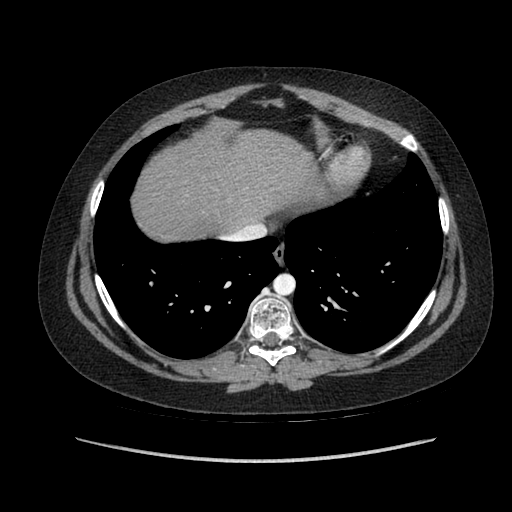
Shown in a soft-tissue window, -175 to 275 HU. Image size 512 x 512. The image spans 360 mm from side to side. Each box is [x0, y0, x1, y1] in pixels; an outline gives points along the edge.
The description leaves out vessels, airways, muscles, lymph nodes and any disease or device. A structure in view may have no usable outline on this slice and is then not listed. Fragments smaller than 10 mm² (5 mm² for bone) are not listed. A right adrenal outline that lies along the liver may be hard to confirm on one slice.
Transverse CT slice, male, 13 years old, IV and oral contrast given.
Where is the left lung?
Outline 410,153 425,168 437,198 441,257 435,280 396,335 366,351 340,351 313,337 296,314 296,278 284,260 286,229 301,216 345,200 372,198 404,169 with a hole 328,295 348,311 335,310 325,299 with a hole 320,303 328,306 326,312 319,305.
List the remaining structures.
- Vertebral canal: outline 271,331 279,336 282,340 282,344 275,348 269,348 262,343 262,339 264,336
- Right lung: outline 169,126 175,128 147,153 127,199 138,230 148,240 163,246 205,240 250,242 268,236 277,240 271,255 279,270 249,302 234,335 213,351 189,359 162,353 132,329 104,284 94,253 96,213 110,174 133,146 with a hole 229,279 232,284 225,290 223,285 with a hole 206,303 212,306 208,312 203,310
- Heart: outline 354,143 363,144 369,149 371,154 370,164 360,183 351,192 343,195 332,188 327,178 326,167 339,150
- Esophagus: [273, 243, 283, 265]
- Liver: outline 211,116 239,120 245,127 277,130 298,142 317,158 325,193 214,239 158,243 136,225 132,216 130,200 136,180 156,151 197,133
- Bone: outline 100,183 103,185 103,189 97,207 95,211 92,213 90,210 92,195 96,187; outline 97,277 101,280 105,287 120,322 118,322 112,316 104,304 96,286; outline 268,295 273,295 276,299 281,300 287,309 291,330 284,338 282,338 274,331 268,331 261,337 255,337 250,331 252,325 252,307; outline 253,346 256,346 266,351 280,350 287,346 291,346 295,350 292,353 281,357 274,364 271,364 265,358 252,353 250,351 250,348; outline 431,293 434,294 433,301 423,318 409,333 392,345 391,344 395,342 408,328 412,319; [402, 135, 416, 149]; outline 441,200 445,204 448,215 448,225 446,230 443,229 440,219 439,202
- Body surface (skin): outline 230,66 304,66 374,78 417,99 444,127 477,190 489,235 493,271 493,302 487,332 474,357 451,378 413,395 352,411 312,415 209,415 158,407 110,391 74,369 53,345 40,314 38,267 50,213 77,157 106,118 136,94 178,76